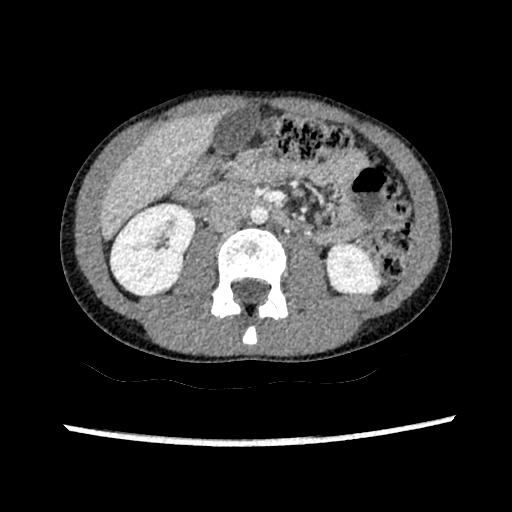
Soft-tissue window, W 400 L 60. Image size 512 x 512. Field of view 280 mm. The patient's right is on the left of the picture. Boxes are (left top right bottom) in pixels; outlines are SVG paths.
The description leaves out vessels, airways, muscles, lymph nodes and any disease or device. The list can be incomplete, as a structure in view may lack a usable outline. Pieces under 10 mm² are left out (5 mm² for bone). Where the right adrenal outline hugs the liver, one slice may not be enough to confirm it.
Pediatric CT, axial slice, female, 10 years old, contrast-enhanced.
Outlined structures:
Liver: outline M217 112L219 117L200 155L163 194L132 213L106 239L100 226V214L107 186L117 169L165 122Z
Right kidney: outline M166 203L179 205L189 212L195 223L193 234L182 252V266L176 281L155 295H138L125 288L115 277L110 263L112 247L120 231L133 217L147 208Z
Large intestine: outline M208 148L229 158V161L218 177L212 184L187 201H174L171 199L169 193L173 186L186 169Z; outline M281 112L297 113L348 126L363 142L372 147L378 155L377 162L372 163L362 149L341 150L323 162L303 161L273 153L262 142L260 125L267 116Z; outline M382 162L387 163L405 183L411 196L414 214L413 242L405 270L401 280L388 288L382 285L377 267L358 242L363 237L388 227L398 226L401 222L384 198L383 189L388 176L378 167V164Z
Duodenum: outline M225 182H236L248 186L253 195L269 203L284 214L289 219L288 223L284 226L280 225L266 207L257 203H253L246 207H240L230 202L214 205L202 216H195L189 208V203L205 190Z
Gallbladder: (211 104 259 154)
Small intestine: outline M249 148H263L278 158L315 164H323L339 152L360 150L386 176L380 194L399 222L355 239L312 245L287 226L293 219L320 227L328 226L339 208L336 190L332 186L319 187L310 179L251 184L225 178L224 170L232 159Z
Left kidney: (326 241 379 293)
Skeleton: outline M249 228L267 231L281 244L285 268L280 275L279 285L285 298L287 309L285 317L275 319L260 316L259 307L268 299L272 287L264 279L255 277L236 278L230 282L232 299L240 308L238 313L221 318L211 312L213 293L219 285L220 248L232 234Z; (243 326 256 344)
Outer skin contour: outline M215 87L291 88L323 94L384 122L417 149L435 174L445 197L451 225V252L438 291L411 322L369 346L324 359L202 363L160 357L131 347L106 333L84 312L67 283L60 254L62 214L78 170L98 144L129 118L177 96Z